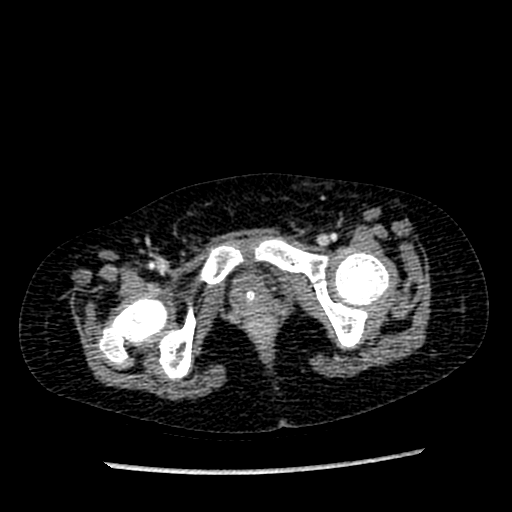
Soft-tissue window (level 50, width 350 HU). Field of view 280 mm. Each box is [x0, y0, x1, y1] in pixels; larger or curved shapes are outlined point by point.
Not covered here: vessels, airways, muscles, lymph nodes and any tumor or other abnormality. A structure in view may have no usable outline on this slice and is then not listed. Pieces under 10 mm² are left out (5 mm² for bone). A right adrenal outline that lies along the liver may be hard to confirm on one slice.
Pediatric CT, axial slice, girl, 8 years old, with intravenous and oral contrast.
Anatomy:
Bladder at [230, 274, 265, 304]. The rectum is at [242, 311, 278, 344]. Upper right femur: outline 144,299 155,300 162,304 165,310 165,318 162,325 154,332 136,341 124,339 122,347 127,356 126,358 120,361 110,359 99,347 104,330 111,326 118,315 127,307 138,300. Upper left femur: [334, 254, 389, 306]. Remaining bones at outline 190,310 195,320 191,342 190,365 184,375 171,378 166,373 159,361 161,355 160,342 171,331 180,330 184,326; [202, 246, 242, 284]; outline 267,240 279,240 304,252 327,257 323,279 329,298 334,303 340,303 350,309 362,310 367,315 361,336 356,343 352,346 344,346 339,341 334,327 316,295 314,284 318,284 322,280 320,278 313,282 303,272 291,272 266,259 256,258 256,248. Body surface (skin) at outline 258,173 298,174 386,186 417,195 445,211 472,245 487,286 487,327 475,353 436,383 379,409 323,425 240,435 188,431 132,419 65,399 37,381 22,355 18,324 28,284 39,264 52,250 79,234 116,220 179,188.